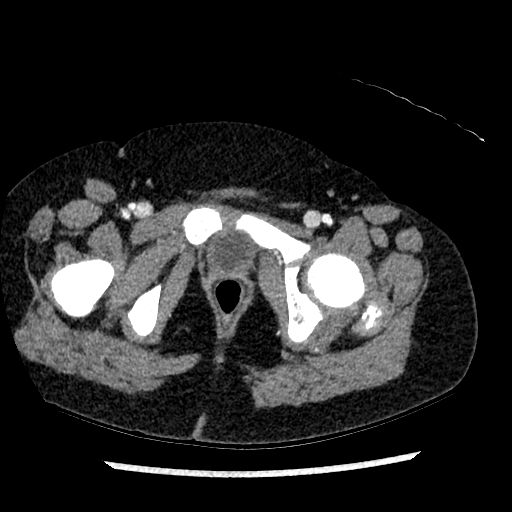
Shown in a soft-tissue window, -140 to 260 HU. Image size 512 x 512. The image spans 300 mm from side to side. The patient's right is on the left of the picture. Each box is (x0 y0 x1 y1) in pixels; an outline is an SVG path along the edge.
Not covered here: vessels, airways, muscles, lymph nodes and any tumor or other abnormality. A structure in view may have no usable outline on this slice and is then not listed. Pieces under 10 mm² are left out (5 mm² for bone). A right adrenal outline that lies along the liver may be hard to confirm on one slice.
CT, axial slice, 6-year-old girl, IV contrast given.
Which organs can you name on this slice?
Urinary bladder, rectum, uterus and cervix, right proximal femur and left proximal femur.
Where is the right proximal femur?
Outline M89 260H102L110 264L113 269L112 278L86 315L73 316L66 312L54 297L51 281L53 276L63 267Z.
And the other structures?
Urinary bladder: (206 230 254 273)
Rectum: (213 279 243 319)
Uterus and cervix: (209 271 248 278)
Left proximal femur: (307 252 364 308); (361 300 383 328)
Other bones: (128 285 160 336); (183 207 221 244); outline M242 215H250L269 223L294 239L308 245L309 249L302 257L287 264L285 263L281 252L277 248H267L261 246L245 230L236 227V222Z; outline M296 266L299 268L295 277L298 290L307 295L317 306L322 315V318L309 335L304 340L299 342L292 340L287 333L289 318L284 281L285 269L287 267Z
Skin surface: outline M215 120L259 124L301 138L361 172L388 196L422 214L449 236L467 268L477 314L475 349L457 385L413 409L363 427L303 441L262 445H224L153 437L82 417L44 397L20 354L1 297V214L11 191L40 165L80 146L102 141L123 142L167 124Z